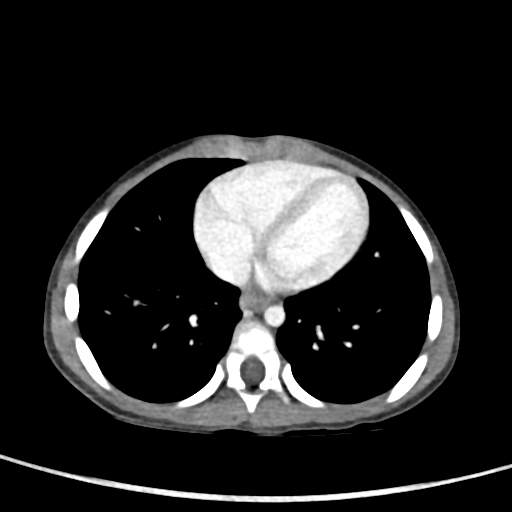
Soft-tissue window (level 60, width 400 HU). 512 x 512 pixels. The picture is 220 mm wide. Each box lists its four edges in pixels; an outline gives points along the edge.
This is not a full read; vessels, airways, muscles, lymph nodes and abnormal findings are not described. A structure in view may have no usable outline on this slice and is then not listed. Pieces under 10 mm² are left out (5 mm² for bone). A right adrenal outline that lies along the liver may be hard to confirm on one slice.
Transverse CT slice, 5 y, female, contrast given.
Structures:
- Right lung: outline (215, 158) (236, 160) (238, 163) (213, 176) (198, 191) (191, 208) (191, 235) (205, 268) (218, 280) (238, 290) (237, 309) (241, 315) (231, 330) (225, 352) (215, 363) (204, 385) (190, 395) (172, 401) (141, 399) (123, 391) (104, 374) (82, 334) (78, 319) (80, 265) (110, 213) (131, 190) (175, 162) with a hole (123, 291) (148, 302) (150, 307) (133, 308) (131, 301) (121, 294) with a hole (194, 312) (198, 314) (201, 325) (192, 330) (187, 317); area 48.0 cm²
- Heart: outline (269, 159) (298, 160) (345, 172) (357, 181) (368, 206) (365, 238) (348, 266) (321, 284) (287, 294) (260, 291) (220, 279) (204, 261) (193, 234) (196, 199) (208, 183) (232, 169); area 35.3 cm²
- Esophagus: outline (246, 289) (268, 295) (273, 299) (273, 301) (262, 312) (242, 308) (239, 305) (239, 300) (242, 295) (242, 292); area 1.1 cm²
- Vertebral canal: outline (246, 358) (258, 358) (263, 362) (265, 373) (263, 379) (259, 383) (250, 384) (246, 383) (242, 379) (240, 375) (240, 364)
- Left lung: outline (364, 181) (397, 209) (423, 255) (429, 282) (429, 312) (423, 342) (403, 374) (380, 393) (360, 401) (340, 403) (315, 397) (296, 380) (292, 365) (278, 347) (276, 338) (288, 319) (284, 305) (289, 298) (314, 298) (332, 288) (362, 254) (371, 225) (370, 201) (361, 184) with a hole (316, 323) (322, 325) (326, 337) (325, 342) (319, 343) (318, 352) (311, 348); area 33.9 cm²
- Bone: left=64, top=285, right=79, bottom=319; left=76, top=213, right=105, bottom=257; outline (78, 339) (82, 340) (89, 349) (107, 384) (105, 387) (98, 383) (91, 376) (80, 359) (76, 349) (76, 341); outline (250, 325) (259, 326) (269, 334) (279, 360) (280, 370) (288, 367) (297, 384) (316, 399) (320, 403) (319, 406) (306, 404) (295, 397) (281, 378) (281, 386) (278, 390) (263, 389) (261, 383) (266, 369) (263, 362) (254, 354) (247, 355) (239, 367) (239, 374) (243, 382) (242, 391) (258, 397) (252, 410) (248, 409) (241, 393) (229, 385) (225, 375) (215, 390) (206, 398) (192, 405) (182, 406) (180, 404) (204, 387) (218, 367) (226, 369) (227, 358) (236, 349) (235, 343) (238, 336); outline (422, 356) (425, 358) (425, 365) (417, 380) (403, 395) (397, 399) (391, 400) (389, 398) (394, 387) (415, 361); left=403, top=211, right=432, bottom=259; left=428, top=297, right=441, bottom=337
- Body surface (skin): outline (206, 135) (288, 135) (333, 146) (366, 163) (416, 208) (443, 252) (459, 305) (460, 332) (455, 360) (443, 381) (426, 398) (388, 419) (339, 432) (304, 431) (277, 436) (241, 432) (192, 433) (138, 425) (113, 417) (63, 376) (46, 349) (43, 317) (52, 268) (68, 236) (87, 209) (135, 166) (178, 143)